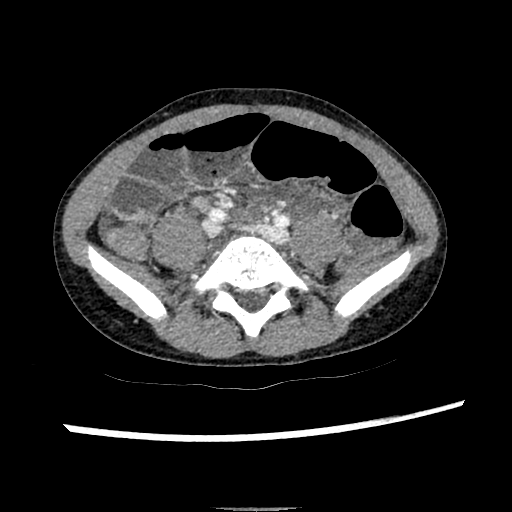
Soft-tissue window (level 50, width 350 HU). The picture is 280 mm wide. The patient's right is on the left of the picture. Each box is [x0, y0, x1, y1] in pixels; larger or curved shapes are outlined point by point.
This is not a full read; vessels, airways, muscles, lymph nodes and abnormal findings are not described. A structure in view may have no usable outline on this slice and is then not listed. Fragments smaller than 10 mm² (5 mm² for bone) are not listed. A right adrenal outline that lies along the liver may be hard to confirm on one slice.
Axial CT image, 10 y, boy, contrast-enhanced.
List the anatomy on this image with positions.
Small bowel: outline 248,112 266,113 269,120 248,148 251,167 267,184 248,182 247,185 267,190 293,180 320,180 331,193 351,200 346,215 318,209 312,218 291,221 282,213 287,203 278,199 274,204 260,206 264,217 261,223 235,222 230,219 229,211 238,206 234,200 238,192 228,185 228,176 218,175 210,180 211,183 197,183 193,192 164,209 149,236 134,227 112,225 106,230 102,242 97,227 100,214 121,176 153,139
Large bowel: [106, 227, 148, 262]; outline 275,119 336,135 368,157 403,216 403,233 391,251 349,271 339,273 335,270 350,231 352,199 332,191 318,178 292,178 279,184 263,178 251,163 250,150 258,135
Bone: outline 89,247 91,247 112,265 149,290 160,301 165,313 158,318 148,315 128,295 98,273 93,268 88,257; outline 241,237 254,237 269,244 307,288 290,285 284,292 290,306 269,317 255,336 248,335 231,313 216,309 212,305 218,291 226,292 248,313 255,313 283,287 282,283 273,281 260,287 240,288 223,281 216,288 200,290 196,287 197,282 226,246; outline 405,252 410,255 409,261 401,274 370,296 354,312 345,316 338,312 336,306 347,292
Body surface (skin): outline 217,88 279,88 330,102 379,135 426,181 437,198 445,221 445,260 431,297 405,326 369,346 322,359 291,365 217,367 177,363 137,353 103,335 79,312 64,288 54,255 54,221 64,192 99,152 131,127 174,100